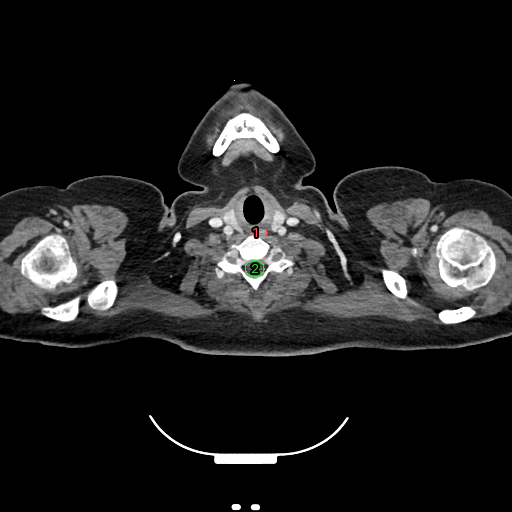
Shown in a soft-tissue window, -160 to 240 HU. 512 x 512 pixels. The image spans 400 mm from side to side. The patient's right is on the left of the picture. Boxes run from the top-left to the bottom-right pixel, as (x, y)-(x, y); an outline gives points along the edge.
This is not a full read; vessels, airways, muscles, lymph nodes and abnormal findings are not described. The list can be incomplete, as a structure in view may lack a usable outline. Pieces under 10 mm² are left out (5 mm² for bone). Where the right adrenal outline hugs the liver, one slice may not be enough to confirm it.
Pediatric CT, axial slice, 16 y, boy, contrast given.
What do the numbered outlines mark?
1: esophagus
2: spinal canal
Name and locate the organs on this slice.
Spinal canal: (245, 260)-(264, 276)
Esophagus: (251, 229)-(267, 235)
Skeleton: (22, 236)-(75, 288); (46, 300)-(77, 320); (88, 281)-(115, 307); outline (240, 114) (249, 114) (258, 119) (274, 137) (278, 144) (278, 149) (273, 152) (267, 149) (253, 137) (240, 137) (233, 139) (222, 153) (215, 155) (213, 151) (214, 144) (227, 123); (219, 260)-(241, 272); (236, 236)-(268, 259); (245, 275)-(264, 287); (267, 258)-(291, 271); (384, 271)-(405, 297); outline (453, 229) (464, 230) (478, 236) (492, 250) (495, 267) (485, 283) (471, 288) (463, 284) (451, 286) (441, 277) (436, 256) (437, 247) (443, 235); (440, 307)-(473, 323)
Outer skin contour: outline (237, 88) (262, 94) (284, 113) (313, 157) (309, 182) (324, 194) (331, 194) (343, 178) (354, 172) (381, 166) (409, 168) (436, 182) (479, 180) (510, 193) (511, 335) (448, 349) (347, 346) (307, 355) (213, 355) (148, 336) (91, 347) (60, 347) (1, 337) (1, 194) (32, 186) (62, 187) (93, 176) (123, 176) (151, 184) (170, 201) (184, 192) (188, 185) (178, 165) (192, 133) (207, 111) (227, 92)